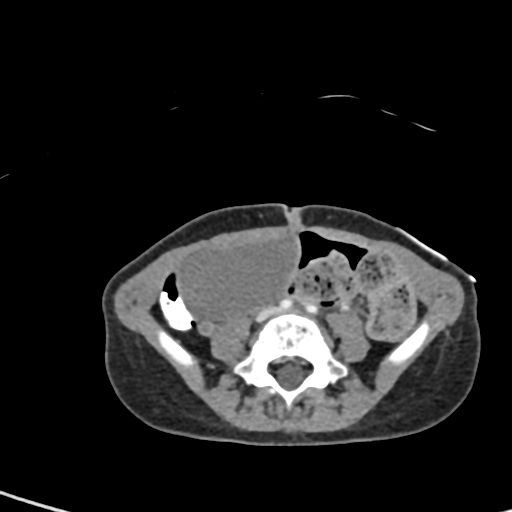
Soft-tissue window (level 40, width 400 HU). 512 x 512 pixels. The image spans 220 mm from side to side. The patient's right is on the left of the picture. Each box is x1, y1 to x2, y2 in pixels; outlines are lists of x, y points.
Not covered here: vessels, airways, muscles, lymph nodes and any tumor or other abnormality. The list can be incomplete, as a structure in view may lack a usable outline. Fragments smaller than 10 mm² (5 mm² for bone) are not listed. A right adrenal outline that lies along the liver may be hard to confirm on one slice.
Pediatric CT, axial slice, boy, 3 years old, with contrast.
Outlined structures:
[{"structure": "large intestine", "location": ["outline [173, 271, 176, 273, 177, 287, 181, 301, 186, 310, 197, 319, 197, 325, 191, 330, 173, 329, 166, 321, 160, 307, 159, 300, 164, 281, 167, 275]", "outline [305, 229, 387, 250, 395, 256, 411, 282, 417, 306, 415, 324, 404, 337, 397, 341, 382, 341, 368, 336, 365, 326, 369, 305, 362, 293, 330, 308, 284, 294, 300, 255, 296, 234]"], "area": "18.5 cm²"},
{"structure": "urinary bladder", "location": ["outline [280, 234, 291, 234, 296, 238, 298, 256, 278, 302, 217, 320, 202, 319, 187, 308, 178, 281, 178, 272, 187, 255, 202, 248]"], "area": "14.1 cm²"},
{"structure": "bones", "location": ["x1=160 y1=332 x2=191 y2=364", "outline [287, 314, 312, 321, 330, 355, 346, 370, 345, 374, 329, 381, 322, 388, 307, 387, 289, 404, 279, 392, 270, 391, 270, 385, 257, 386, 249, 383, 235, 370, 251, 354, 264, 327, 274, 318] with a hole [281, 355, 300, 355, 314, 365, 314, 371, 296, 390, 282, 389, 266, 371, 267, 363]", "outline [423, 324, 426, 324, 427, 332, 420, 345, 409, 356, 400, 361, 394, 361, 390, 359, 390, 356, 393, 352]"]},
{"structure": "skin surface", "location": ["outline [259, 203, 328, 205, 362, 212, 404, 230, 448, 258, 469, 276, 476, 294, 480, 353, 472, 385, 454, 411, 431, 427, 396, 438, 331, 445, 262, 446, 196, 439, 161, 431, 139, 419, 124, 405, 110, 382, 105, 364, 103, 297, 111, 279, 131, 260, 190, 220, 221, 208]"]}]